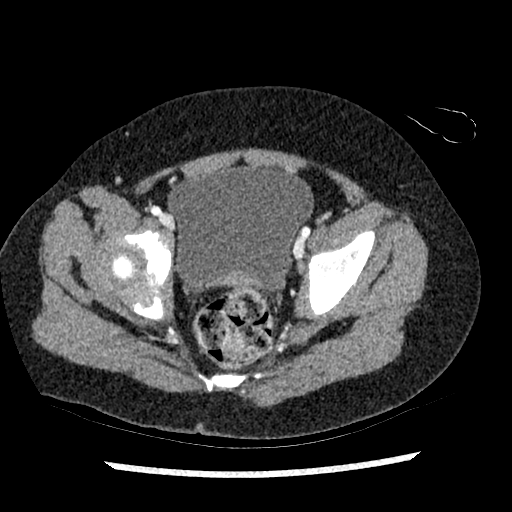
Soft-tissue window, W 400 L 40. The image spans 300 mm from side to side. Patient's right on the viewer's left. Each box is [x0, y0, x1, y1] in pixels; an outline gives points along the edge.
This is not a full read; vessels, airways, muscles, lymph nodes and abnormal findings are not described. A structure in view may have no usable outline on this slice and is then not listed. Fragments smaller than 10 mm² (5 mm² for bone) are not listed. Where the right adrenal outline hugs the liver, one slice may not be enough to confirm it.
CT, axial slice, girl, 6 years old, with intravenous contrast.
Structures:
| Structure | Location |
|---|---|
| Urinary bladder | outline 236,165 272,167 297,176 311,189 313,211 291,241 289,269 278,283 268,285 252,273 235,271 188,287 176,271 177,224 168,208 167,196 183,178 |
| Rectum | outline 238,287 253,288 267,300 274,317 275,341 268,353 255,363 241,369 226,370 212,363 200,351 192,332 192,321 205,303 |
| Uterus and cervix | outline 233,273 245,273 254,276 264,286 264,289 259,289 245,284 218,285 211,287 205,286 206,284 214,280 |
| Right femoral head | outline 121,254 127,255 132,260 135,266 134,275 130,279 121,279 117,277 112,270 112,262 114,258 |
| Other bones | outline 148,230 157,233 159,241 166,246 171,255 170,266 165,279 162,283 154,285 150,284 149,282 145,252 136,244 129,243 125,239 128,234 140,234; outline 156,297 161,302 162,314 160,317 151,318 141,315 135,311 134,306 136,304 138,303 145,308 149,307 153,303 154,298; outline 224,375 241,376 243,378 238,384 232,387 214,385 211,388 209,388 207,386 206,380 209,380 215,376; outline 363,232 373,234 373,243 357,279 333,307 323,313 314,312 309,299 311,259 317,254 346,246 |
| Skin surface | outline 259,85 310,88 345,98 390,125 425,163 467,229 479,263 481,286 477,313 454,359 424,390 387,413 334,431 278,441 237,441 147,429 46,395 26,367 1,298 1,241 28,207 89,146 106,134 158,104 179,96 217,88 |